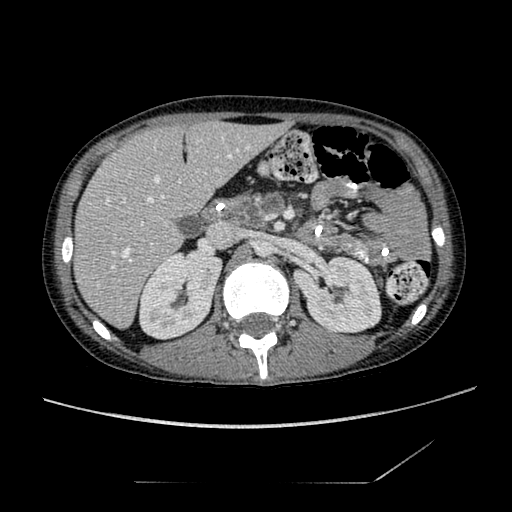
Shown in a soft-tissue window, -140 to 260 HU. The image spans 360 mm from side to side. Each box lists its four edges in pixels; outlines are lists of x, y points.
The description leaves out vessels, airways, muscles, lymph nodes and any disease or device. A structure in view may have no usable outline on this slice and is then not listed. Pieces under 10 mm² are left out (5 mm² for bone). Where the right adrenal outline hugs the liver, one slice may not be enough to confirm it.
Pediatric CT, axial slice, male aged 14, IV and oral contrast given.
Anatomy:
- Liver: outline (214, 121) (246, 125) (293, 123) (216, 188) (199, 211) (179, 215) (173, 220) (182, 242) (143, 282) (130, 325) (115, 327) (87, 304) (76, 283) (73, 269) (74, 225) (81, 196) (102, 161) (137, 134) (153, 128)
- Right kidney: outline (188, 251) (216, 257) (221, 261) (209, 311) (193, 329) (169, 339) (155, 338) (147, 334) (140, 324) (142, 292) (156, 269) (169, 256)
- Gallbladder: left=176, top=215, right=203, bottom=238
- Duodenum: left=200, top=197, right=234, bottom=222; left=296, top=218, right=337, bottom=248
- Pancreas: left=233, top=191, right=284, bottom=229
- Spinal canal: left=243, top=312, right=271, bottom=335
- Large intestine: left=257, top=128, right=318, bottom=182; left=385, top=259, right=431, bottom=305
- Left kidney: outline (335, 257) (347, 257) (361, 263) (373, 278) (381, 316) (367, 329) (357, 332) (333, 331) (317, 323) (308, 312) (305, 294) (294, 279) (294, 271) (303, 268) (319, 277) (321, 271)
- Small intestine: outline (328, 125) (360, 128) (369, 134) (371, 142) (386, 144) (400, 155) (425, 206) (426, 228) (430, 237) (429, 259) (414, 257) (370, 267) (356, 257) (328, 249) (342, 232) (364, 233) (366, 229) (360, 220) (361, 213) (378, 209) (362, 198) (336, 201) (319, 211) (312, 209) (310, 192) (321, 175) (310, 130)
- Skeleton: left=62, top=238, right=72, bottom=261; left=93, top=321, right=110, bottom=339; outline (246, 263) (271, 266) (284, 278) (288, 289) (288, 300) (285, 309) (279, 315) (275, 316) (260, 311) (251, 312) (236, 319) (229, 314) (223, 295) (226, 279) (237, 267); outline (272, 331) (275, 333) (277, 339) (276, 342) (267, 350) (267, 375) (264, 378) (262, 378) (260, 376) (259, 367) (255, 354) (250, 348) (243, 348) (239, 344) (239, 337) (244, 333) (251, 336) (254, 339) (261, 339) (266, 334); left=412, top=305, right=425, bottom=323; left=432, top=227, right=444, bottom=245
- Outer skin contour: outline (222, 94) (308, 98) (352, 106) (403, 126) (431, 151) (449, 179) (459, 205) (465, 236) (465, 269) (451, 311) (420, 347) (393, 363) (315, 383) (222, 387) (205, 383) (172, 384) (114, 369) (94, 358) (70, 334) (50, 301) (42, 271) (46, 216) (65, 168) (92, 138) (131, 116) (175, 100)